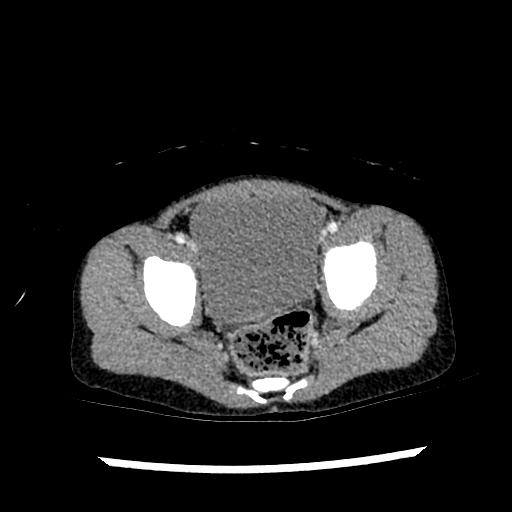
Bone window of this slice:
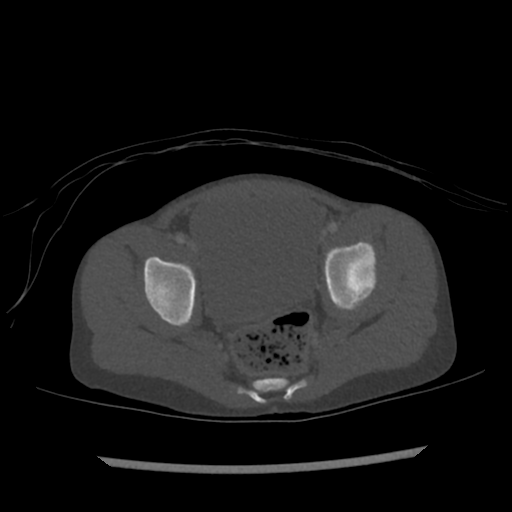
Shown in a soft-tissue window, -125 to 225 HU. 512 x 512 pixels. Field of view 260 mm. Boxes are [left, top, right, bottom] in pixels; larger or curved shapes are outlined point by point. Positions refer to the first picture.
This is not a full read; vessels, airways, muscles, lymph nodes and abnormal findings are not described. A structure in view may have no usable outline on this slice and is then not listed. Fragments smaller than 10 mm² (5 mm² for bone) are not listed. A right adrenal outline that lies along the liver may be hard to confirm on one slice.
Transverse CT slice, girl, 5 years old, with intravenous contrast.
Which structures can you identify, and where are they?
| Structure | Location |
|---|---|
| Large intestine | outline 297,308 307,308 311,311 313,322 310,328 295,327 268,322 268,319 274,315 |
| Urinary bladder | outline 242,195 295,197 311,203 317,221 316,280 312,294 294,305 223,321 210,316 204,306 201,257 189,217 194,207 204,199 |
| Rectum | outline 255,324 279,325 307,331 311,335 311,346 304,371 299,374 271,373 256,377 243,374 234,361 229,339 236,329 |
| Uterus and cervix | [237, 314, 268, 322] |
| Skeleton | outline 151,256 157,256 164,261 183,263 189,266 193,272 196,281 194,307 189,321 181,326 172,325 162,319 145,296 143,268 145,260; outline 278,377 287,380 288,382 284,387 280,389 272,389 257,392 257,394 265,400 265,402 257,402 246,393 237,392 239,387 245,390 252,390 256,392 257,390 252,385 254,381 264,378; [284, 380, 307, 399]; outline 359,241 367,242 373,247 376,260 376,282 370,294 359,305 353,309 342,309 337,307 329,296 324,274 324,261 330,249 349,246 |
| Outer skin contour | outline 247,174 291,178 349,200 386,206 406,214 426,230 443,266 455,337 453,358 442,374 403,391 336,409 252,417 176,411 96,389 77,377 71,363 73,289 80,264 91,247 118,228 148,216 195,188 |